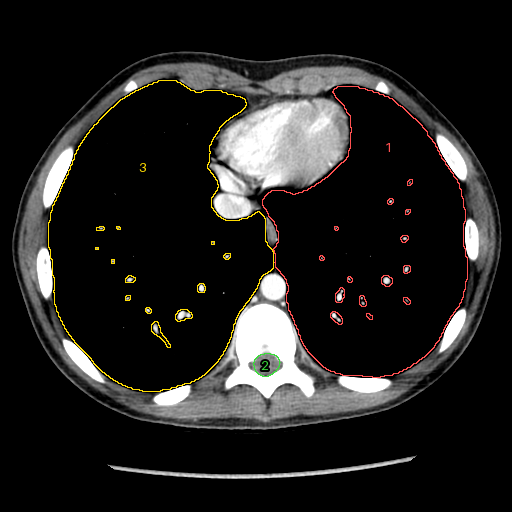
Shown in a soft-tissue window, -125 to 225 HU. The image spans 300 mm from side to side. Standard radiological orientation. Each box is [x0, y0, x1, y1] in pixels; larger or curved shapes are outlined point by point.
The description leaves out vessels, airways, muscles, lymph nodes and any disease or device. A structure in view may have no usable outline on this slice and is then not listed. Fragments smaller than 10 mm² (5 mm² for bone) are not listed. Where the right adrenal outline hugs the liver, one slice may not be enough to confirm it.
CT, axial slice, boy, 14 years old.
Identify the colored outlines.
1: left lung
2: spinal canal
3: right lung
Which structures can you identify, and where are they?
Spinal canal: [253, 353, 280, 376]
Right lung: outline 158,80 176,80 196,92 221,90 245,99 245,107 219,128 209,146 207,167 218,184 211,206 226,220 246,218 259,211 265,218 265,240 273,251 273,268 259,280 235,320 223,354 204,375 170,389 142,391 122,385 102,372 64,328 54,304 48,222 74,154 89,130 120,99 with a hole 181,309 186,309 192,316 178,321 175,315 with a hole 155,321 170,345 169,347 151,330 151,325
Left lung: outline 337,86 372,90 402,106 435,143 457,179 463,198 467,279 461,302 434,347 416,363 392,375 342,375 323,367 307,351 288,310 286,280 275,267 273,248 278,241 278,232 262,205 262,199 271,190 294,194 313,186 348,155 350,116 332,92 with a hole 384,275 392,279 388,286 381,282 with a hole 341,287 344,296 337,302 335,294 with a hole 333,311 341,317 340,324 330,316
Heart: outline 304,97 328,98 344,110 348,120 348,142 339,162 320,178 302,187 265,188 244,195 223,191 211,164 221,130 235,118 265,104
Esophagus: [266, 218, 274, 233]
Bones: [36, 249, 51, 296]; outline 68,149 70,149 72,153 71,160 67,170 53,200 50,204 45,205 43,201 43,192 48,174 59,156; outline 65,340 74,344 87,357 99,374 102,381 94,379 86,373 69,356 64,347 63,343; [126, 81, 136, 90]; [155, 386, 189, 405]; outline 259,304 269,304 282,311 288,318 295,336 293,363 311,380 313,387 311,395 307,396 297,385 290,382 277,386 268,397 248,383 226,386 227,379 241,364 235,345 239,319 246,309 with a hole 264,350 268,350 283,362 281,369 267,376 247,366 249,361; [230, 347, 233, 357]; [340, 377, 389, 392]; [376, 82, 386, 91]; outline 438,136 442,136 445,138 457,150 463,159 466,167 466,174 463,179 460,178 453,171 442,154 438,145; outline 460,310 463,310 465,312 463,325 451,343 441,351 440,348 446,328 454,315; [465, 220, 478, 258]
Skin surface: outline 175,51 210,52 250,60 310,54 341,54 370,60 393,70 411,83 469,144 489,179 497,202 501,226 499,260 485,310 471,341 458,359 420,393 386,411 329,423 271,430 189,429 139,421 105,407 73,384 47,355 26,310 12,257 14,223 26,182 59,130 107,81 138,60